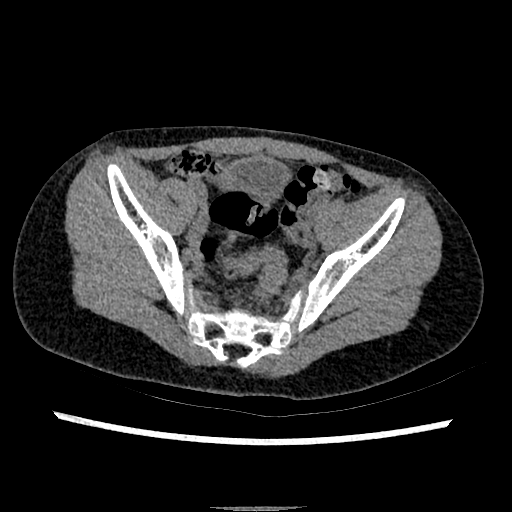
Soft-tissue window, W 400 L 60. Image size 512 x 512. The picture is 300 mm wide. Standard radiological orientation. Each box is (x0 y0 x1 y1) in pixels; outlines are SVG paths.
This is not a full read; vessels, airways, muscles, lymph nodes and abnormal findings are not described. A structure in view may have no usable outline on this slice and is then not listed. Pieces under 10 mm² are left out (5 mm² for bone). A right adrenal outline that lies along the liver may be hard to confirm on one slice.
Axial CT, 9-year-old female.
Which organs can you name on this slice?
Large intestine and urinary bladder.
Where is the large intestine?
Outline M182 148L197 149L210 154L222 167L219 175L214 178L205 176L186 178L170 170L165 164L167 159L177 150Z; outline M305 163L324 164L338 172H346L359 181L360 189L356 193L341 190L331 196L318 195L303 214L298 244H289L279 228L268 237H239L233 243V254L265 245L281 249L287 257L288 266L287 278L281 289L272 296H258L254 289L260 268L244 277L228 279L218 263L204 264L198 246L213 230L207 211L213 198L221 192L242 190L279 208L284 204L283 188Z.
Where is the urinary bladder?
Outline M249 156H261L276 160L289 170L290 175L287 181L271 199H266L245 189L228 187L220 182V175L229 164Z.
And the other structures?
- Skeleton: outline M110 164L119 168L143 210L174 241L182 267L184 299L182 313L168 299L143 250L115 209L107 175Z; outline M297 293L300 295L299 306L289 324L291 335L285 346L279 348L280 353H267L253 363L242 366L238 360L246 357L252 351V348L245 343L233 340L224 342L221 346L226 358L220 360L207 347L193 342L195 336L189 327V320L193 313L224 316L239 312L256 319L259 318L262 321L276 323L289 311L292 300Z with a hole M206 320L218 323L225 331L226 337L224 339L206 340L203 337V325Z with a hole M268 330L273 334L270 346L264 348L251 340L258 331Z; outline M397 198L404 200V206L399 221L386 244L349 279L319 315L300 331L298 327L309 293L308 287L325 259L330 254L345 249L357 241Z
- Outer skin contour: outline M161 126H244L296 132L370 150L414 168L457 212L479 257L483 297L472 328L450 352L401 377L355 393L313 400L264 395L225 396L123 379L45 350L24 328L16 310L12 284L18 236L34 199L54 172L89 144L119 130Z